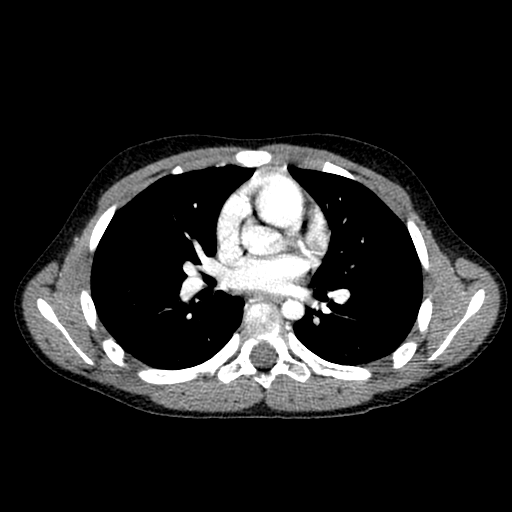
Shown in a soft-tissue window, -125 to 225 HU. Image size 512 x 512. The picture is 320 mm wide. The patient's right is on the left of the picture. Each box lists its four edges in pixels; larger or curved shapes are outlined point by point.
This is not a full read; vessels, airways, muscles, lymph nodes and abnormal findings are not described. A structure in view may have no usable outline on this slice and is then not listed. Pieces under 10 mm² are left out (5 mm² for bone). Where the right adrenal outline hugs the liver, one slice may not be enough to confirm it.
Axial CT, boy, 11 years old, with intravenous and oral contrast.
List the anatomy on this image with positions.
| Label | Position |
|---|---|
| Right lung | outline (226, 166) (247, 168) (251, 173) (219, 208) (215, 219) (215, 251) (212, 254) (208, 255) (199, 241) (183, 230) (198, 260) (185, 259) (181, 263) (185, 276) (176, 299) (184, 306) (195, 306) (207, 301) (199, 297) (204, 290) (210, 290) (212, 295) (219, 291) (239, 298) (243, 302) (239, 324) (218, 350) (198, 363) (180, 367) (155, 365) (125, 348) (100, 318) (92, 296) (96, 251) (115, 215) (159, 180) |
| Heart | outline (264, 170) (289, 174) (318, 206) (329, 231) (327, 246) (311, 278) (292, 295) (266, 288) (229, 292) (220, 289) (216, 282) (220, 210) (240, 184) |
| Spinal canal | left=251, top=344, right=277, bottom=368 |
| Esophagus | left=254, top=290, right=282, bottom=303 |
| Left lung | outline (294, 168) (334, 174) (360, 184) (398, 219) (411, 239) (421, 273) (421, 298) (409, 330) (384, 355) (352, 360) (345, 349) (341, 359) (331, 361) (307, 347) (294, 330) (294, 325) (308, 310) (312, 312) (311, 322) (316, 327) (321, 323) (322, 315) (332, 314) (360, 321) (330, 307) (331, 304) (342, 306) (349, 302) (352, 293) (347, 287) (326, 289) (323, 300) (315, 295) (317, 287) (312, 284) (312, 279) (322, 265) (332, 240) (328, 203) (325, 203) (325, 212) (291, 173) with a hole (351, 262) (356, 266) (344, 274) (341, 267) |
| Bones | outline (39, 299) (43, 300) (52, 309) (57, 320) (67, 332) (71, 340) (91, 360) (92, 362) (90, 364) (85, 361) (77, 352) (62, 331) (41, 313) (37, 304); left=80, top=291, right=95, bottom=328; outline (113, 206) (114, 209) (111, 218) (96, 245) (91, 249) (89, 245) (89, 240) (96, 223) (100, 217); left=103, top=340, right=123, bottom=365; outline (235, 334) (239, 336) (237, 348) (213, 372) (199, 371) (194, 377) (189, 380) (169, 384) (157, 384) (148, 382) (139, 375) (140, 372) (150, 369) (182, 370) (202, 364) (219, 352); left=173, top=166, right=181, bottom=173; outline (273, 322) (277, 323) (279, 326) (277, 334) (286, 345) (288, 354) (297, 362) (305, 365) (309, 371) (309, 376) (304, 381) (300, 381) (287, 374) (279, 373) (274, 376) (269, 386) (265, 387) (255, 378) (260, 378) (264, 373) (267, 374) (277, 363) (279, 355) (272, 344) (265, 339) (259, 339) (252, 346) (248, 355) (248, 359) (254, 367) (255, 372) (241, 374) (227, 383) (223, 382) (218, 377) (220, 369) (230, 364) (239, 355) (246, 341) (254, 336) (269, 332) (271, 330) (268, 326); left=236, top=151, right=270, bottom=166; left=248, top=304, right=269, bottom=322; outline (289, 333) (291, 333) (304, 347) (321, 359) (341, 366) (354, 366) (363, 368) (369, 372) (369, 376) (361, 380) (346, 380) (336, 378) (332, 375) (324, 375) (322, 373) (316, 372) (292, 350) (288, 342); left=323, top=162, right=352, bottom=177; left=393, top=342, right=416, bottom=368; outline (409, 222) (412, 222) (421, 234) (427, 252) (427, 267) (423, 265) (416, 250) (416, 247) (408, 229); left=418, top=299, right=432, bottom=331; outline (479, 290) (483, 290) (484, 292) (484, 298) (479, 308) (461, 324) (442, 352) (434, 359) (430, 359) (429, 358) (443, 343) (448, 334) (461, 321) (467, 311) (472, 297) |
| Skin surface | outline (315, 132) (355, 138) (398, 158) (419, 179) (450, 227) (502, 279) (508, 298) (501, 324) (488, 345) (468, 365) (399, 403) (356, 415) (318, 419) (193, 419) (141, 411) (83, 387) (52, 371) (30, 349) (15, 317) (14, 301) (18, 286) (60, 230) (89, 183) (116, 155) (142, 142) (180, 134) (270, 138) |